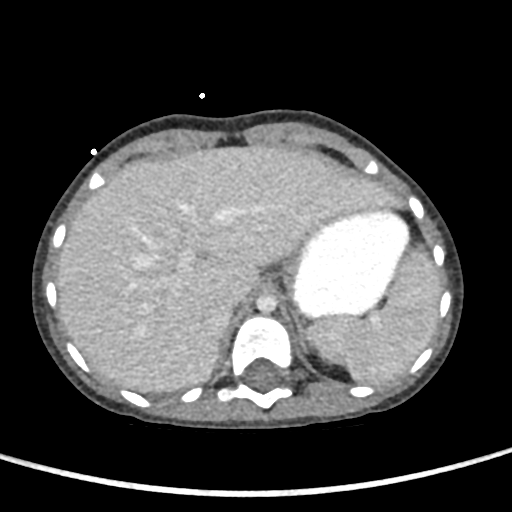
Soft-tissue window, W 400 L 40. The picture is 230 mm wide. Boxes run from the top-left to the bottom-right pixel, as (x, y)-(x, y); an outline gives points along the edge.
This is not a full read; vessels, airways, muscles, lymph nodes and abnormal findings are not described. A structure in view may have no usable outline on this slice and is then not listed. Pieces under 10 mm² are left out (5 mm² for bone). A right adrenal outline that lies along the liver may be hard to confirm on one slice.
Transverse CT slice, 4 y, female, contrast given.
Structures:
| Label | Position |
|---|---|
| Liver | outline (244, 144) (269, 144) (306, 152) (380, 182) (405, 203) (358, 206) (326, 215) (304, 231) (287, 255) (262, 264) (258, 280) (235, 306) (206, 381) (177, 391) (132, 390) (111, 383) (82, 356) (68, 332) (58, 304) (56, 275) (72, 219) (112, 177) (138, 160) (171, 152) |
| Spinal canal | outline (258, 358) (265, 358) (271, 361) (279, 368) (282, 374) (281, 383) (276, 387) (265, 392) (260, 392) (251, 388) (245, 383) (243, 378) (244, 370) |
| Stomach | outline (360, 208) (393, 210) (409, 227) (409, 246) (385, 297) (363, 316) (305, 319) (286, 292) (285, 264) (312, 226) (333, 215) |
| Left adrenal gland | outline (287, 304) (290, 305) (294, 310) (306, 332) (312, 349) (311, 352) (308, 354) (305, 353) (301, 347) (296, 321) (287, 308) |
| Spleen | outline (416, 245) (423, 247) (432, 258) (441, 284) (433, 335) (421, 354) (390, 381) (378, 384) (357, 382) (344, 365) (331, 363) (319, 352) (307, 329) (323, 320) (365, 319) (380, 308) (388, 298) (404, 259) |
| Bones | (46, 283)-(56, 305); (53, 225)-(65, 246); (67, 344)-(88, 370); (90, 173)-(104, 188); (122, 390)-(148, 406); (182, 388)-(201, 402); outline (241, 384) (260, 394) (265, 394) (276, 388) (288, 389) (291, 393) (286, 397) (278, 398) (268, 407) (262, 407) (246, 397) (240, 398) (233, 396) (225, 400) (221, 400) (219, 398) (218, 393) (220, 391) (233, 391) (236, 390); outline (255, 317) (275, 320) (283, 327) (289, 342) (289, 363) (283, 367) (266, 357) (260, 356) (253, 359) (237, 375) (234, 372) (232, 359) (236, 338) (243, 324); (351, 387)-(372, 396); (365, 161)-(377, 173); (409, 198)-(423, 218); (411, 349)-(431, 372); (433, 245)-(443, 264); (440, 292)-(450, 315) |
| Skin surface | outline (272, 109) (314, 112) (350, 128) (387, 155) (431, 200) (453, 239) (463, 282) (459, 324) (444, 361) (420, 390) (389, 409) (352, 419) (285, 429) (196, 431) (141, 421) (98, 405) (78, 390) (60, 370) (46, 348) (34, 318) (34, 257) (52, 210) (99, 149) (141, 123) (174, 114) (229, 116) |